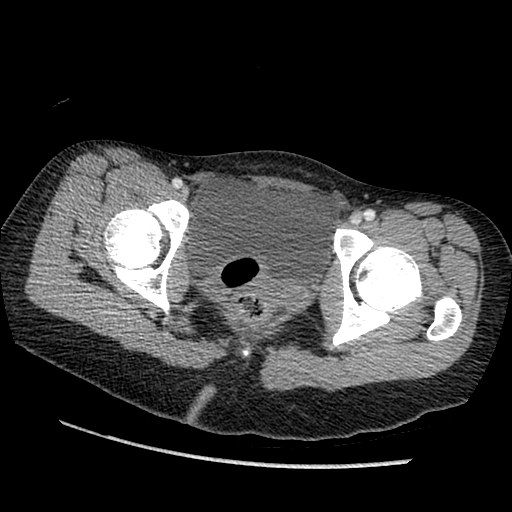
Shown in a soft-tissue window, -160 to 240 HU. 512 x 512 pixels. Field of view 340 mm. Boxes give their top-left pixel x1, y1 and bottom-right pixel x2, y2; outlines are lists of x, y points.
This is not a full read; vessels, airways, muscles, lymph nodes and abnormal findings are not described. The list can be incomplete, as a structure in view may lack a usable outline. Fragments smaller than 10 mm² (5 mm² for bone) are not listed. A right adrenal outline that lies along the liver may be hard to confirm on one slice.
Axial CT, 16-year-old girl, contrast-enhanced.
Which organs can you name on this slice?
Urinary bladder, rectum, uterus and cervix, right femoral head and left femoral head.
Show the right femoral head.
Outline [132, 209, 141, 210, 149, 214, 157, 222, 161, 233, 159, 252, 156, 257, 149, 263, 136, 267, 128, 267, 116, 262, 108, 251, 105, 236, 105, 229, 109, 221, 120, 212].
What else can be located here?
Urinary bladder: outline [217, 177, 241, 180, 278, 192, 318, 192, 339, 202, 329, 259, 318, 283, 304, 285, 275, 279, 269, 275, 267, 263, 250, 252, 225, 259, 204, 277, 192, 277, 186, 238, 193, 203, 201, 188]
Rectum: outline [237, 293, 257, 294, 266, 300, 270, 305, 271, 312, 269, 319, 262, 327, 253, 329, 245, 327, 238, 322, 231, 314, 229, 308, 230, 299, 233, 295]
Uterus and cervix: outline [243, 254, 253, 255, 262, 261, 269, 280, 282, 285, 299, 286, 302, 291, 301, 299, 290, 307, 279, 307, 274, 305, 264, 293, 258, 290, 240, 290, 234, 292, 222, 290, 216, 282, 215, 271, 226, 261]
Left femoral head: outline [382, 248, 395, 248, 407, 253, 417, 266, 420, 280, 420, 294, 392, 311, 385, 311, 367, 303, 358, 292, 355, 281, 359, 265, 370, 253]; outline [447, 297, 453, 300, 459, 307, 459, 323, 451, 335, 444, 338, 431, 340, 427, 335, 427, 331, 434, 321, 435, 305, 439, 300]
Other bones: outline [170, 199, 179, 202, 188, 211, 188, 220, 180, 244, 168, 268, 166, 296, 169, 307, 166, 312, 125, 284, 117, 276, 115, 267, 120, 265, 136, 268, 149, 264, 157, 257, 160, 252, 162, 233, 158, 222, 147, 211, 151, 205]; x1=244 y1=351 x2=247 y2=354; outline [337, 229, 357, 230, 373, 242, 373, 245, 351, 267, 348, 285, 354, 300, 359, 306, 364, 301, 370, 306, 384, 311, 390, 317, 387, 323, 360, 335, 358, 338, 334, 345, 333, 337, 339, 329, 343, 315, 341, 266, 334, 250, 334, 235]
Skin surface: outline [87, 140, 119, 140, 194, 156, 279, 150, 311, 158, 367, 184, 446, 196, 480, 211, 510, 245, 511, 271, 510, 296, 501, 326, 473, 389, 458, 405, 428, 413, 389, 431, 329, 441, 275, 440, 255, 435, 216, 435, 162, 419, 124, 403, 32, 354, 16, 340, 1, 296, 1, 224, 51, 159, 69, 146]